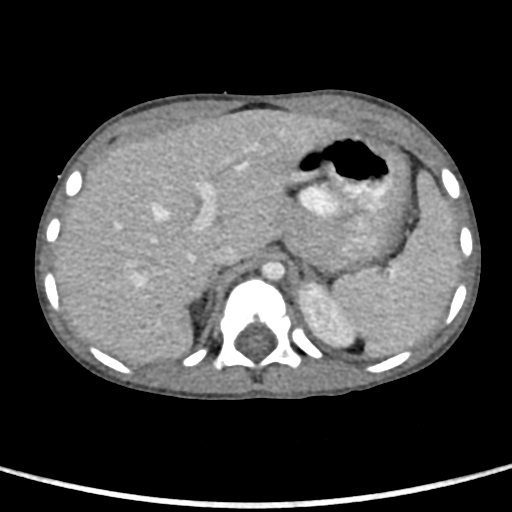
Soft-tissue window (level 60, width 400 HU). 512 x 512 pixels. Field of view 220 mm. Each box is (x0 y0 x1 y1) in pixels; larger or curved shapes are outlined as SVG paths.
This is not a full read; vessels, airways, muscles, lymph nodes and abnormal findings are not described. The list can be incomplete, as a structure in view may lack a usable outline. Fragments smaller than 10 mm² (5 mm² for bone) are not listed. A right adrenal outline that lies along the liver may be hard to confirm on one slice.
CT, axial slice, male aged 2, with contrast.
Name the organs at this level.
Spinal canal, liver, spleen, stomach, pancreas, small intestine, right adrenal gland, left adrenal gland and left kidney.
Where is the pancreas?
Outline M284 195L293 200L309 215L339 222L345 226L343 242L331 261L328 272L317 269L303 258L293 254L287 247L279 226Z; 5.5 cm².
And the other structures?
Spinal canal: (240 325 273 358)
Liver: outline M248 110H273L326 118L345 124L352 130L316 142L295 160L281 193L273 235L252 257H244L228 243L211 250L215 263L209 282L185 308L191 323L192 343L182 358L137 367L80 340L69 327L60 305L56 257L65 215L84 189L88 169L101 155L128 142Z; 76.5 cm²
Spleen: outline M421 168L432 176L453 214L459 269L444 311L432 329L401 348L368 355L364 339L350 313L332 292V284L347 274L366 270L387 272L392 268L422 217L416 190L417 173Z; 20.9 cm²
Stomach: outline M352 132L378 138L405 152L411 173L409 212L403 238L387 262L331 276L333 262L347 236L348 227L343 221L356 211L357 206L331 177L325 176L292 190L288 189L287 181L296 161L305 152L324 140Z; 18.5 cm²
Small intestine: (295 178 356 220); 3.1 cm²
Right adrenal gland: (200 288 214 327)
Left adrenal gland: outline M295 258L302 260L312 268L326 283H323L317 279H306L304 277L305 275L302 269L296 262Z
Left kidney: (299 282 356 348); 4.4 cm²
Bones: (45 274 57 308); (46 219 59 241); (66 171 81 195); (91 348 129 372); (184 349 205 366); outline M253 279L272 286L283 300L284 314L290 322L287 330L289 346L300 359L295 367L278 361L261 364L278 345L274 332L261 321L248 323L233 341L234 348L250 360L252 366L223 363L218 368L215 365L224 342L220 323L228 299L237 286Z; (292 329 321 357); (368 352 409 372); (442 169 459 197); (447 286 466 322); (460 228 471 255)
Skin surface: outline M322 89L360 92L402 108L433 134L457 166L475 213L481 261L473 308L452 345L432 363L393 381L350 393L295 399L208 400L159 395L108 381L75 360L55 337L43 314L35 284L34 254L38 225L46 201L62 169L80 145L111 117L157 98L208 92L277 94Z